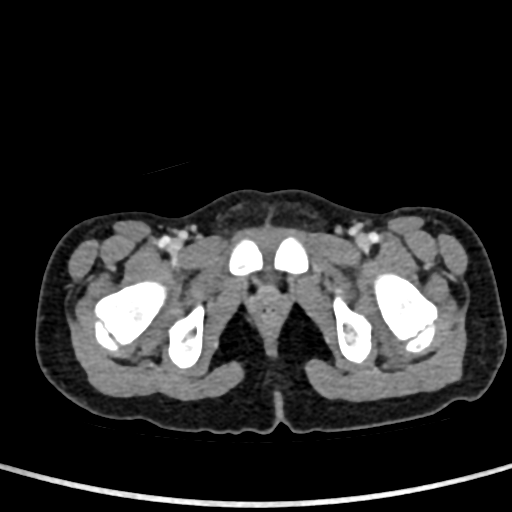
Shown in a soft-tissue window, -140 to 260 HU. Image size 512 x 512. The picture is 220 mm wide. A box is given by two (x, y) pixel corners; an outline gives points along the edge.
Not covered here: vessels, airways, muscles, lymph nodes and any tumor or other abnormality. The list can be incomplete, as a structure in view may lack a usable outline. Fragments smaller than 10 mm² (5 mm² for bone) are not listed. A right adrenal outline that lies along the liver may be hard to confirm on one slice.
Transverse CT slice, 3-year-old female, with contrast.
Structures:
The urinary bladder is at (251, 271)-(282, 285). The rectum is at (254, 300)-(282, 335). Right proximal femur at outline (143, 281) (156, 281) (165, 285) (167, 288) (165, 303) (134, 340) (117, 350) (103, 347) (95, 336) (94, 325) (98, 319) (94, 311) (96, 304) (108, 295). Left proximal femur: outline (382, 273) (393, 273) (404, 278) (436, 307) (437, 317) (433, 322) (435, 327) (433, 338) (421, 351) (406, 351) (406, 346) (412, 338) (401, 340) (384, 320) (374, 290) (374, 280). The other bones are at (169, 309)-(203, 367); (230, 241)-(261, 275); (274, 239)-(307, 273); (334, 300)-(370, 361). The skin surface is at outline (240, 190) (303, 190) (363, 211) (425, 206) (460, 218) (477, 235) (487, 253) (503, 313) (510, 326) (510, 350) (491, 384) (478, 397) (427, 417) (337, 433) (284, 430) (253, 435) (184, 433) (138, 421) (100, 417) (65, 397) (44, 374) (34, 343) (40, 286) (50, 256) (60, 239) (77, 224) (96, 216) (114, 212) (184, 214).